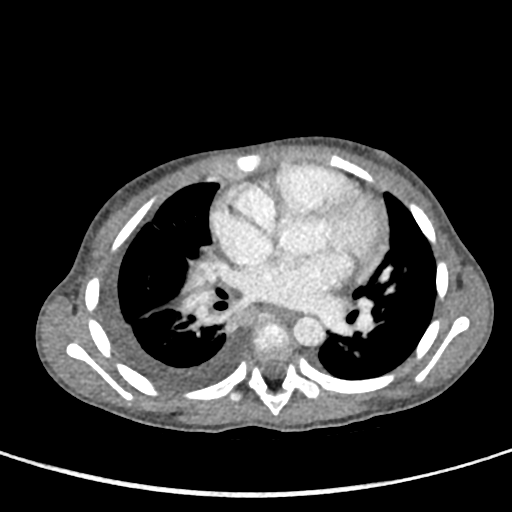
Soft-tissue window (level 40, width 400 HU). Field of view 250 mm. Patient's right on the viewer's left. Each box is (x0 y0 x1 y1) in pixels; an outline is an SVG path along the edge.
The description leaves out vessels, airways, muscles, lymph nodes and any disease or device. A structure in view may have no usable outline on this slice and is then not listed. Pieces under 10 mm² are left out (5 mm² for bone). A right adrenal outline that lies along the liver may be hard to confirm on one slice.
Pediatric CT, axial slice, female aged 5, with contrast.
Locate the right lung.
Outline M194 184L217 185L207 210L209 241L198 247L195 256L184 257L183 281L176 294L136 318L144 320L153 314L172 310L177 315L169 327L170 331L176 334L189 332L199 340L206 329H213L212 339L223 340L204 361L178 367L157 359L142 346L132 322L122 311L118 279L122 261L138 233L147 224L158 229L153 220L160 207L177 192Z.
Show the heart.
Outline M302 161L327 166L362 185L378 197L387 216L385 252L371 273L351 290L347 310L330 327L317 315L255 300L242 293L210 226L212 205L224 187L274 166Z.
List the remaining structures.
Spinal canal: (265 360 286 379)
Left lung: outline M387 194L399 201L411 215L429 245L435 263L431 316L410 353L388 371L372 377H339L322 362V347L333 337L334 343L344 352H350L360 360L363 354L352 346L353 340H367L371 332L388 320L386 317L378 320L376 314L381 316L394 303L379 307L363 290L369 285H379L384 287L381 292L384 297L400 291L398 280L392 278L393 264L390 261L384 263L392 248Z
Esophagus: (262 304 293 321)
Left nipple region: (376 150 391 162)
Bones: outline M70 344L78 345L120 388L127 392L130 395V397H124L88 363L81 359L71 356L67 352V348Z; (86 279 99 309); outline M91 321H95L101 327L107 337L109 342V353L107 355L103 354L100 351L92 338L89 328V324Z; outline M148 203L149 207L143 216L125 239L115 247L114 241L124 226L144 205Z; outline M120 365L128 367L145 378L153 388L154 392L152 394H148L134 387L120 373L118 369Z; outline M241 364L245 365L244 377L224 395L211 399H196L189 396V394L192 392L212 386L224 380L231 375Z; (238 156 258 171); outline M301 360H304L319 372L341 380H368L384 376L391 377V380L386 385L377 389L358 393H341L319 386L317 394L313 397L308 396L296 387L291 391L285 403L274 413L250 385L253 371L257 370L259 372L265 384L266 392L275 396L284 392L283 383L290 367L299 376H303L300 369Z; (259 325 281 344); (331 156 370 179); (411 206 435 239); outline M461 317H465L468 320V326L464 330L456 334L449 341L426 375L421 380H418L417 376L428 365L437 352L455 321Z; (417 322 438 356); (436 264 447 295)
Skin surface: outline M301 136L342 138L381 150L409 168L434 195L483 272L493 302L489 337L463 374L444 391L415 407L349 425L298 432L245 428L203 433L153 427L94 407L61 387L46 370L38 354L36 324L44 302L69 270L88 227L107 200L144 172L183 156Z